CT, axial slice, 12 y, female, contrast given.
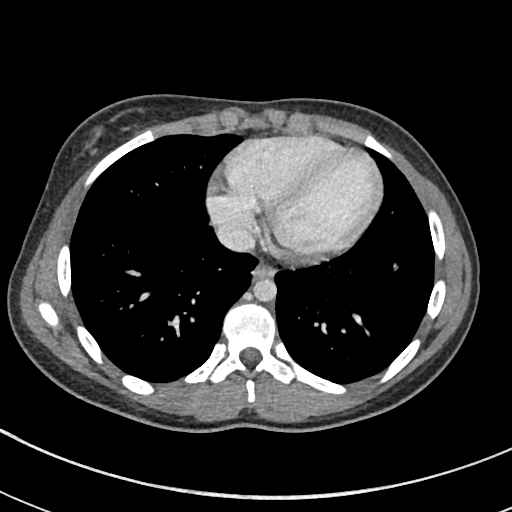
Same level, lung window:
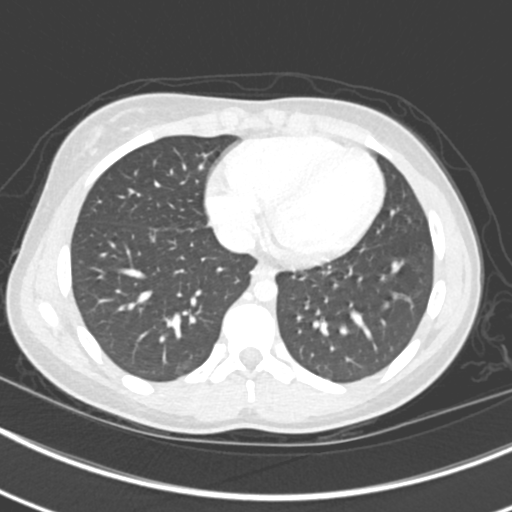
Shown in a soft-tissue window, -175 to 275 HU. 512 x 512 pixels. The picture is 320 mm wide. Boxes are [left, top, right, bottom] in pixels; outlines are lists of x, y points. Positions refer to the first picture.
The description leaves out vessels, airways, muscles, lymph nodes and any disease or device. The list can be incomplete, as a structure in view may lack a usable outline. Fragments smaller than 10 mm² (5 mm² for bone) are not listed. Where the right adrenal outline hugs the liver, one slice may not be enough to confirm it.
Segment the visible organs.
Right lung: outline 221,134 232,134 239,140 223,152 207,176 203,197 207,224 223,247 238,254 248,254 256,263 249,272 251,278 247,288 227,308 209,356 176,379 149,381 119,367 84,324 72,292 72,233 88,191 104,171 129,152 165,136 211,138 with a hole 131,267 143,276 137,278 122,271 with a hole 143,291 151,294 143,302 138,302 137,298 with a hole 175,313 180,314 181,335 178,338 165,321; area 120.1 cm²
Right breast: outline 135,105 142,105 147,108 145,116 137,125 112,137 89,159 79,163 72,163 70,161 71,148 85,131 112,116 116,112; area 7.1 cm²
Heart: outline 268,133 329,137 353,144 371,156 381,178 381,201 361,233 341,250 292,264 254,251 229,249 218,239 206,202 212,172 237,145; area 71.6 cm²
Vertebral canal: [240, 347, 260, 366]
Esophagus: [253, 262, 275, 281]; area 1.3 cm²
Left lung: outline 373,153 386,158 403,175 423,209 433,247 433,283 421,320 409,342 397,355 372,375 337,383 303,367 286,348 276,318 278,286 275,278 285,270 295,272 321,266 345,254 363,236 380,210 386,190 384,176 with a hole 395,261 401,265 393,272 391,265 with a hole 353,311 362,317 370,331 369,338 351,318 with a hole 315,321 324,321 328,325 326,336 313,326; area 77.0 cm²
Bone: [39, 303, 57, 325]; [57, 246, 70, 295]; outline 78,327 84,328 96,342 100,351 100,363 96,361 82,345 78,337; outline 147,131 151,132 153,139 129,150 112,162 89,183 86,183 88,177 95,167 106,156 120,146; [122, 375, 153, 394]; outline 245,304 260,306 271,316 274,334 269,353 273,357 294,370 290,361 276,353 276,346 281,343 295,364 324,380 340,385 345,390 339,394 325,392 300,381 295,375 289,382 284,383 264,369 258,371 256,367 263,356 252,346 245,347 238,354 245,368 243,370 235,369 218,382 210,378 213,370 203,381 187,382 186,377 210,357 217,344 223,344 225,350 213,369 215,370 228,357 229,341 224,332 225,320 232,309; [246, 380, 254, 402]; [365, 136, 390, 156]; outline 415,340 419,341 419,345 411,359 389,379 382,381 383,377 394,360; [428, 281, 445, 318]; [429, 212, 444, 258]
Body surface (skin): outline 149,94 253,101 285,98 336,100 382,114 411,134 439,167 457,196 473,233 479,260 479,295 473,320 459,349 439,374 396,407 345,425 304,432 238,427 206,433 174,431 129,419 72,395 46,376 24,352 10,325 7,290 12,270 52,164 67,138 98,110 120,100